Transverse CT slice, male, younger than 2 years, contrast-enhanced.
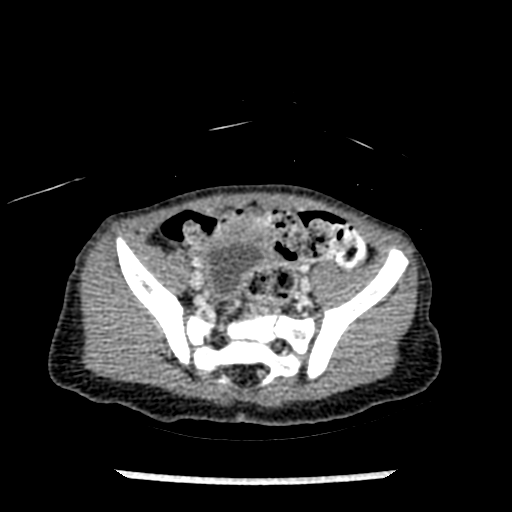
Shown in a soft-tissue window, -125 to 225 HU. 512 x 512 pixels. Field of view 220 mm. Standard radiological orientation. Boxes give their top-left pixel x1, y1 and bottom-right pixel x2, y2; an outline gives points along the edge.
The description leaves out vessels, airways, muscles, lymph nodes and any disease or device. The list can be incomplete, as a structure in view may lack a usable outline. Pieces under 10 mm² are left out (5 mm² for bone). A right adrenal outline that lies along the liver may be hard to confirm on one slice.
On this slice:
| Organ or tissue | Where |
|---|---|
| Large intestine | outline [191, 205, 203, 205, 219, 212, 249, 206, 330, 210, 359, 230, 367, 243, 368, 254, 354, 271, 343, 269, 331, 258, 307, 261, 297, 267, 291, 265, 297, 277, 293, 297, 284, 304, 268, 305, 248, 299, 243, 290, 248, 274, 270, 263, 268, 248, 259, 239, 248, 235, 231, 236, 212, 242, 196, 253, 188, 253, 158, 234, 158, 223, 164, 217] |
| Urinary bladder | outline [231, 239, 252, 239, 258, 242, 266, 250, 267, 259, 263, 265, 254, 267, 247, 273, 236, 295, 214, 297, 210, 293, 205, 276, 205, 252, 210, 246] |
| Bones | outline [118, 238, 124, 241, 140, 263, 176, 298, 181, 306, 182, 318, 180, 321, 187, 348, 186, 360, 180, 358, 173, 351, 159, 322, 128, 285, 119, 262]; x1=188 y1=317 x2=209 y2=344; outline [267, 315, 286, 316, 295, 320, 311, 318, 313, 321, 314, 330, 303, 353, 298, 353, 283, 337, 276, 336, 264, 344, 277, 356, 293, 355, 299, 362, 294, 374, 277, 375, 269, 382, 263, 383, 271, 368, 261, 361, 218, 364, 211, 369, 197, 365, 194, 355, 199, 349, 207, 347, 219, 351, 235, 341, 228, 333, 231, 324]; outline [392, 249, 399, 250, 407, 260, 401, 275, 385, 295, 348, 325, 333, 348, 323, 371, 315, 377, 310, 377, 308, 362, 321, 329, 324, 313, 349, 301, 365, 288, 378, 274] |
| Skin surface | outline [236, 184, 285, 184, 313, 190, 388, 222, 411, 239, 429, 273, 431, 312, 441, 348, 438, 371, 425, 389, 406, 399, 338, 421, 264, 427, 157, 421, 123, 407, 86, 399, 54, 380, 49, 369, 49, 350, 64, 291, 78, 254, 95, 230, 111, 216, 124, 211, 204, 188] |